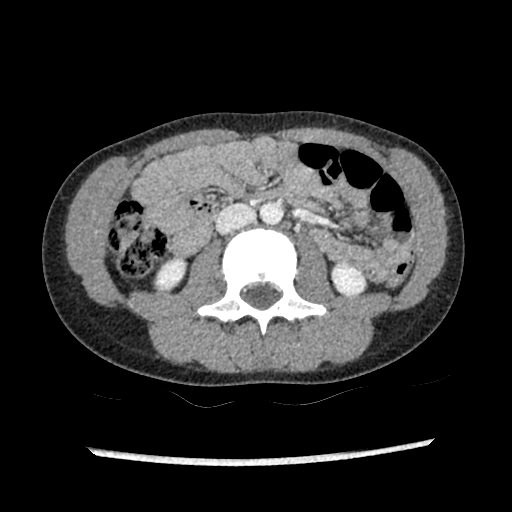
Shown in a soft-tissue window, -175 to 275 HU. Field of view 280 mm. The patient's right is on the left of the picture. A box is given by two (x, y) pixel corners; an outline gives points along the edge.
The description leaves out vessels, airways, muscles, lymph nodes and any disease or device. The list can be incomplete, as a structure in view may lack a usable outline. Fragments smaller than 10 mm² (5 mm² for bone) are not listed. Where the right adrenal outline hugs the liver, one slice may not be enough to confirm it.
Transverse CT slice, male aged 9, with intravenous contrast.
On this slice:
Small intestine: outline (264, 136) (327, 142) (365, 152) (375, 157) (397, 181) (409, 204) (414, 239) (407, 254) (392, 263) (383, 282) (368, 281) (352, 263) (326, 258) (307, 231) (323, 227) (347, 242) (368, 246) (377, 246) (376, 240) (347, 219) (297, 207) (282, 198) (252, 198) (229, 203) (215, 216) (213, 232) (206, 245) (186, 258) (171, 252) (170, 236) (161, 226) (146, 222) (146, 205) (131, 193) (130, 184) (150, 160) (200, 144)
Large intestine: outline (122, 198) (133, 198) (140, 202) (144, 206) (145, 223) (148, 226) (159, 227) (169, 239) (167, 254) (156, 263) (150, 274) (142, 279) (131, 280) (123, 277) (114, 265) (114, 254) (105, 245) (110, 217); outline (412, 248) (415, 249) (415, 262) (411, 272) (407, 278) (398, 286) (387, 287) (385, 283) (392, 267) (396, 262) (404, 259) (410, 253)
Right kidney: (155, 258)-(186, 291)
Left kidney: (332, 263)-(365, 295)
Bones: outline (256, 228) (279, 232) (292, 243) (297, 272) (292, 280) (293, 287) (302, 299) (322, 305) (325, 313) (291, 320) (279, 315) (272, 316) (264, 333) (258, 320) (249, 314) (224, 321) (214, 315) (198, 313) (199, 308) (219, 301) (226, 293) (227, 282) (222, 263) (230, 241) (242, 231) with a hole (257, 281) (272, 282) (283, 292) (282, 297) (266, 310) (253, 308) (239, 296) (244, 285)
Skin surface: outline (287, 111) (327, 112) (384, 128) (421, 146) (444, 171) (461, 214) (463, 267) (451, 306) (433, 332) (414, 349) (383, 367) (352, 379) (320, 384) (183, 385) (124, 369) (84, 346) (56, 312) (42, 265) (42, 240) (48, 212) (69, 174) (98, 150) (179, 118) (214, 112)